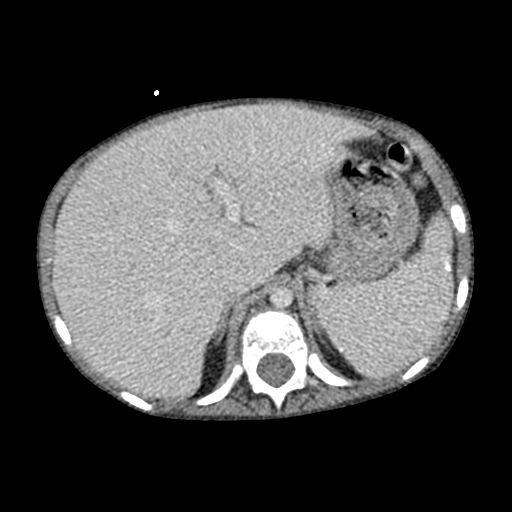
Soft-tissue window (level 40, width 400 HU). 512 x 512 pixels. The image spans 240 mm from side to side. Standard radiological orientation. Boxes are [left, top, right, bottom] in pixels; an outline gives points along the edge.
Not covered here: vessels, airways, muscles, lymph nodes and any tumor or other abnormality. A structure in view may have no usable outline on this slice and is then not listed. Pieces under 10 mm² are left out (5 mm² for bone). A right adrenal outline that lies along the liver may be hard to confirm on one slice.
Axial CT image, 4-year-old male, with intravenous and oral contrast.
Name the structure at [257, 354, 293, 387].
Spinal canal.
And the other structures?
- Liver: outline 244,105 279,105 324,112 351,120 377,133 340,144 331,166 324,172 333,205 331,239 317,247 302,245 261,286 237,294 222,307 205,345 197,388 189,396 177,399 139,393 110,379 82,357 60,311 53,284 55,233 60,212 83,172 114,146 179,118
- Right adrenal gland: [214, 305, 230, 346]
- Stomach: outline 344,151 369,158 393,170 410,191 417,209 417,232 412,243 385,273 367,280 338,281 310,259 315,250 335,237 336,204 328,174
- Spleen: outline 438,210 445,215 453,240 453,294 445,327 429,350 409,365 379,378 368,377 349,364 328,337 317,314 324,293 333,283 374,282 390,274 420,250 422,232
- Large intestine: outline 394,141 399,141 405,144 410,149 412,153 412,164 410,170 420,170 426,176 428,182 422,190 416,190 404,173 397,171 388,164 386,160 387,147
- Skeleton: [55, 317, 70, 344]; [122, 392, 151, 409]; outline 237,365 241,367 241,372 233,380 226,394 217,401 208,404 199,404 199,400 220,388 227,381; outline 269,311 280,312 291,317 301,332 307,349 306,358 315,354 327,370 346,383 329,384 306,363 303,386 287,391 278,406 268,393 254,391 243,365 243,336 252,318 with a hole 269,351 283,352 295,367 291,378 278,388 268,385 256,373 259,359; [403, 358, 427, 379]; [450, 205, 465, 232]; [457, 278, 467, 308]
- Outer skin contour: outline 261,96 314,99 378,112 408,125 434,146 453,172 471,219 474,278 463,324 448,353 432,371 396,391 369,401 294,417 243,421 172,419 143,413 88,380 64,353 50,328 42,305 36,266 37,230 44,203 72,162 92,146 138,120 187,104